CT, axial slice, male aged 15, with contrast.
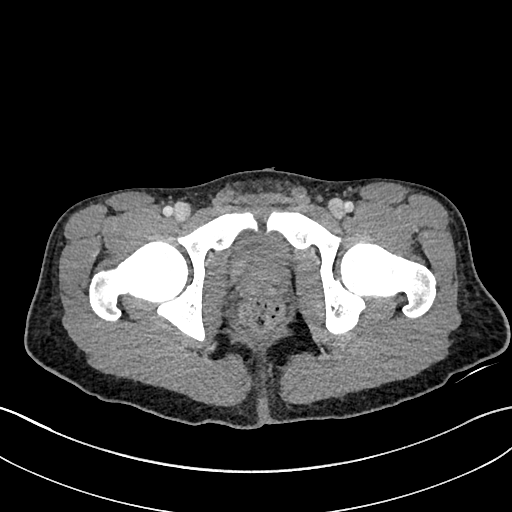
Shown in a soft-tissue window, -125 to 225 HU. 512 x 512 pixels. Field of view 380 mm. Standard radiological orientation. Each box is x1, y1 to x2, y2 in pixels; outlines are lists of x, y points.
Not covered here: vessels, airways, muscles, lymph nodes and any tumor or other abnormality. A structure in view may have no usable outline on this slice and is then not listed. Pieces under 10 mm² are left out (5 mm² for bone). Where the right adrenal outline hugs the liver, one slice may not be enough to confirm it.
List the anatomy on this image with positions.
[{"structure": "urinary bladder", "location": ["outline [271, 232, 278, 232, 281, 235, 286, 245, 284, 250, 256, 250, 244, 253, 240, 253, 237, 251, 236, 245, 238, 237, 240, 235, 244, 233, 266, 234]"]},
{"structure": "rectum", "location": ["outline [262, 297, 280, 300, 285, 305, 286, 313, 281, 325, 269, 337, 261, 342, 256, 342, 252, 340, 241, 328, 236, 319, 235, 313, 241, 302]"]},
{"structure": "right proximal femur", "location": ["outline [152, 241, 169, 244, 183, 257, 187, 277, 180, 292, 173, 298, 161, 302, 142, 299, 127, 292, 119, 293, 116, 297, 119, 316, 112, 320, 101, 317, 90, 304, 89, 287, 92, 277, 99, 272, 116, 268, 136, 250]"]},
{"structure": "left proximal femur", "location": ["outline [360, 243, 377, 245, 430, 271, 435, 279, 435, 296, 424, 313, 409, 317, 403, 312, 402, 308, 409, 303, 404, 291, 399, 290, 385, 296, 361, 295, 345, 286, 340, 269, 342, 258, 350, 248]"]},
{"structure": "other bones", "location": ["outline [247, 212, 252, 215, 257, 228, 243, 228, 226, 248, 216, 250, 211, 247, 205, 254, 201, 296, 204, 338, 202, 340, 193, 338, 157, 312, 162, 302, 176, 297, 193, 280, 191, 258, 178, 238, 186, 236, 221, 215]", "outline [273, 212, 297, 212, 318, 223, 340, 239, 332, 263, 333, 278, 344, 289, 358, 295, 365, 305, 352, 328, 336, 334, 326, 327, 325, 297, 320, 275, 322, 264, 320, 250, 312, 243, 303, 249, 296, 248, 280, 231, 268, 230, 267, 221]"]},
{"structure": "skin surface", "location": ["outline [266, 168, 320, 180, 401, 180, 442, 194, 463, 219, 471, 257, 481, 282, 510, 321, 510, 345, 497, 357, 416, 399, 347, 419, 274, 423, 254, 429, 236, 429, 217, 423, 187, 425, 130, 405, 105, 401, 51, 373, 30, 356, 24, 341, 28, 310, 48, 239, 68, 209, 82, 200, 117, 190, 187, 188, 230, 174]"]}]